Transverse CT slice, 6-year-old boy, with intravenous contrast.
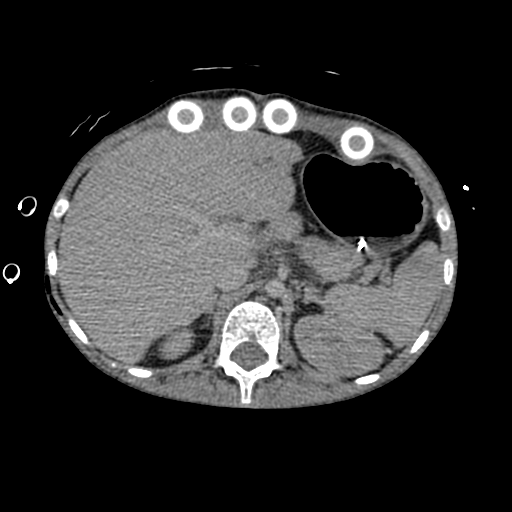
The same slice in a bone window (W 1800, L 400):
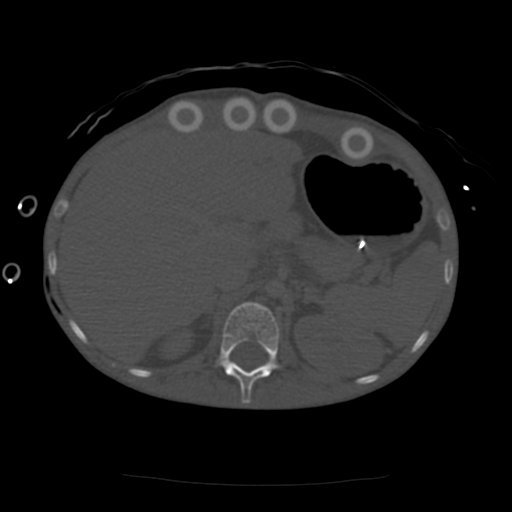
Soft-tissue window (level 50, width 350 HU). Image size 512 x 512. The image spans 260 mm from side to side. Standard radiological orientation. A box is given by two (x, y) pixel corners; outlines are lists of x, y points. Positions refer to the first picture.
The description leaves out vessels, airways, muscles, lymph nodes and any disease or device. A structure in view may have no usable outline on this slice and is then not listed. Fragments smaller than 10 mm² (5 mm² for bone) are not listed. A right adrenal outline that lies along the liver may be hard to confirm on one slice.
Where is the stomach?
Outline (317, 152) (326, 152) (352, 163) (389, 160) (411, 172) (419, 182) (427, 204) (425, 221) (416, 236) (403, 247) (371, 256) (357, 254) (333, 236) (307, 206) (301, 187) (301, 167) (309, 156).
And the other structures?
- Spinal canal: (233, 342)-(265, 368)
- Liver: outline (158, 126) (182, 134) (213, 129) (252, 131) (296, 143) (302, 157) (295, 159) (289, 167) (293, 198) (286, 211) (297, 214) (302, 226) (292, 240) (274, 238) (266, 242) (256, 253) (255, 266) (246, 269) (247, 278) (237, 289) (222, 291) (216, 287) (211, 311) (204, 311) (189, 323) (176, 325) (154, 337) (138, 359) (129, 363) (103, 351) (82, 328) (60, 286) (58, 257) (66, 216) (86, 175) (107, 153)
- Spleen: outline (426, 241) (435, 245) (439, 255) (437, 288) (425, 319) (401, 348) (398, 349) (379, 330) (326, 306) (325, 295) (339, 284) (387, 286) (399, 265)
- Pancreas: (296, 235)-(366, 280); (359, 257)-(390, 283)
- Right kidney: (157, 327)-(194, 359)
- Left kidney: outline (316, 314) (343, 319) (375, 335) (383, 346) (380, 363) (371, 370) (350, 376) (327, 373) (310, 363) (298, 347) (294, 326) (300, 318)
- Bones: (48, 252)-(56, 274); (54, 200)-(68, 215); (69, 320)-(87, 342); (129, 368)-(151, 377); outline (245, 302) (256, 302) (271, 312) (279, 334) (275, 358) (280, 364) (285, 362) (283, 369) (276, 367) (269, 375) (259, 377) (253, 382) (247, 403) (242, 401) (239, 380) (228, 375) (221, 365) (213, 366) (220, 356) (222, 335) (228, 316) (235, 307) with a hole (248, 340) (255, 340) (268, 354) (268, 360) (264, 364) (249, 371) (241, 368) (229, 358) (231, 351) (239, 343); (356, 374)-(378, 383); (411, 331)-(428, 352); (437, 211)-(449, 229); (444, 260)-(453, 283)
- Skin surface: outline (211, 88) (285, 94) (364, 116) (405, 139) (436, 176) (451, 208) (457, 234) (453, 299) (436, 336) (415, 362) (395, 379) (351, 399) (310, 407) (251, 409) (188, 403) (151, 395) (110, 377) (87, 360) (63, 330) (48, 295) (43, 243) (48, 213) (67, 176) (84, 153) (108, 133) (176, 95)